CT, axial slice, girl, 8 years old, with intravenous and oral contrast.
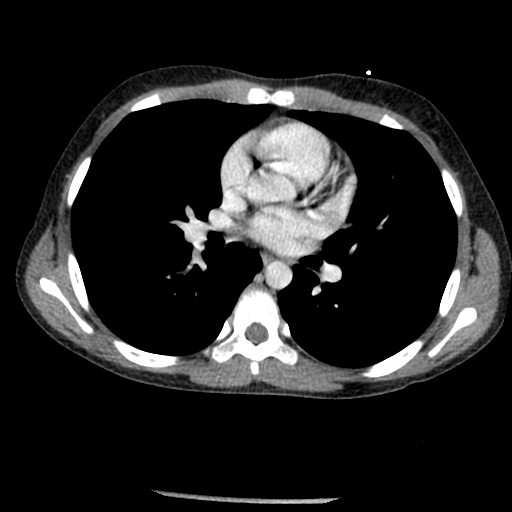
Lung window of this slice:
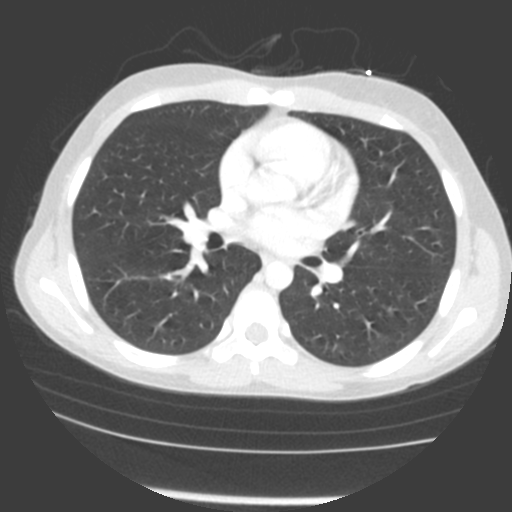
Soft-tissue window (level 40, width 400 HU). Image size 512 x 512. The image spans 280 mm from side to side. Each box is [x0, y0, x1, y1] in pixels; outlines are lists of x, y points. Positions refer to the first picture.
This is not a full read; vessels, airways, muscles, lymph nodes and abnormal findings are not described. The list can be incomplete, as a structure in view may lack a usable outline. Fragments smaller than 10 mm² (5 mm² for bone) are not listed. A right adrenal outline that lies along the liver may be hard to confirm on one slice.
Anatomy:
[{"structure": "right lung", "location": ["outline 185,100 216,100 241,106 264,104 269,110 244,130 223,154 219,163 219,204 201,219 187,203 183,207 185,219 175,217 168,221 183,233 183,239 191,246 189,260 174,273 186,276 194,267 203,272 208,268 202,256 207,250 211,232 221,236 224,247 237,242 256,252 261,268 241,290 211,342 191,353 170,355 147,351 129,343 96,312 88,297 74,250 72,207 96,152 129,114"]},
{"structure": "heart", "location": ["outline 280,118 297,120 319,131 348,159 356,173 351,203 336,229 312,249 287,257 267,251 244,233 223,205 221,185 222,162 232,146 248,132"]},
{"structure": "vertebral canal", "location": ["[246, 324, 264, 342]"]},
{"structure": "esophagus", "location": ["[262, 251, 293, 265]"]},
{"structure": "left lung", "location": ["outline 293,110 340,114 406,132 435,165 455,215 455,258 435,314 412,341 368,365 346,367 314,356 294,338 280,309 278,295 292,282 294,267 297,264 301,266 301,260 306,256 320,257 327,238 354,224 349,216 358,191 358,174 346,148 311,123 293,117 290,114 with a hole 387,213 390,216 384,228 373,232 371,229 with a hole 355,241 358,248 348,257 347,250 with a hole 322,258 339,263 342,278 335,284 324,284 322,292 312,297 309,293 318,280 305,266 316,267"]},
{"structure": "bone", "location": ["outline 42,278 52,281 57,286 71,308 89,326 91,331 87,332 81,327 68,308 59,298 42,289 40,286 40,280", "outline 88,158 89,164 87,170 75,196 72,201 68,203 68,193 74,176 80,165", "outline 70,256 72,256 75,259 79,268 79,272 81,275 86,295 86,307 83,307 79,302 71,283 68,269 68,261", "outline 117,342 121,342 143,352 170,356 173,359 172,363 167,366 161,367 151,367 138,364 128,359 118,349 116,345", "[132, 94, 160, 110]", "outline 256,293 266,294 274,302 279,320 277,336 283,344 295,353 296,359 291,364 269,355 255,361 258,371 253,373 250,365 255,360 240,353 234,353 224,361 218,361 212,356 214,349 234,332 233,322 238,304 245,296 251,297 with a hole 254,321 262,324 268,331 268,339 256,346 244,336 245,329", "[218, 322, 229, 339]", "[248, 88, 293, 105]", "[283, 324, 289, 335]", "outline 415,342 419,342 420,344 418,350 402,366 385,375 375,377 366,375 377,364 393,356", "[380, 115, 401, 128]", "outline 468,307 473,308 475,310 476,318 471,323 455,331 439,350 435,354 430,356 429,353 450,332 460,312", "outline 455,271 459,273 458,288 453,303 447,312 443,314 440,310 440,303 448,280", "outline 445,171 450,175 457,186 462,203 462,209 460,213 456,212 446,190 443,179 443,173"]},
{"structure": "body surface (skin)", "location": ["outline 177,65 209,65 283,78 325,73 369,76 404,86 432,103 466,149 510,238 510,299 493,338 456,367 402,389 368,397 316,399 206,393 140,383 91,363 49,336 20,299 16,265 50,174 78,127 112,89 136,74"]}]